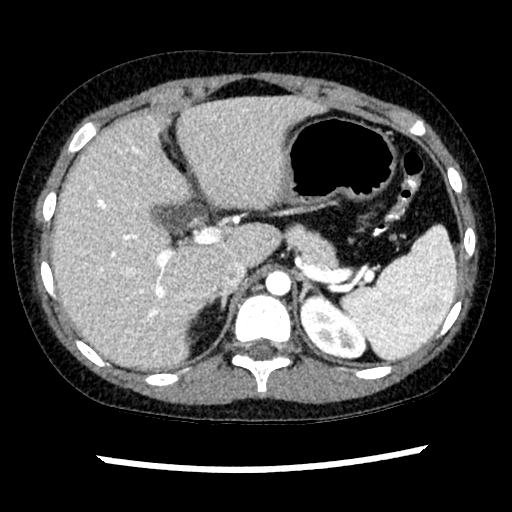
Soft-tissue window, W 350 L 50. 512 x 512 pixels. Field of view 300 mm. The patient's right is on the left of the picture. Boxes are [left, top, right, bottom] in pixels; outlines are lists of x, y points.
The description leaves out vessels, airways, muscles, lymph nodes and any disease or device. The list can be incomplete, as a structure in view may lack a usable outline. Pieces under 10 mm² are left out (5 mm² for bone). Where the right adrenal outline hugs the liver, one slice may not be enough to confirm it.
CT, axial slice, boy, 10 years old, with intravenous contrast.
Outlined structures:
- Spinal canal: outline 259,337 268,338 271,340 273,344 272,354 265,359 253,358 248,352 248,346 250,342 253,339
- Liver: outline 149,114 173,116 171,123 159,133 159,144 189,182 193,192 192,199 170,206 155,205 151,210 153,223 171,238 176,248 216,244 247,222 271,224 280,231 282,239 266,260 245,273 235,289 217,288 207,297 186,331 187,359 161,367 128,369 113,364 99,353 68,314 54,275 53,236 64,185 87,146 118,122; outline 253,95 301,95 329,109 296,123 285,134 282,144 284,194 278,205 264,210 215,208 206,200 178,145 176,118 182,110 192,106
- Gallbladder: outline 195,200 201,201 208,211 209,217 204,223 175,234 163,230 156,224 153,217 155,208 172,208 178,204
- Spleen: outline 436,223 445,228 455,261 453,300 438,329 422,346 399,359 383,359 375,353 367,337 341,305 340,298 363,286 374,287 381,273 394,260 406,256 415,241
- Stomach: outline 327,116 364,122 382,131 391,141 397,155 395,170 391,181 379,195 359,202 336,198 317,206 291,199 288,153 294,134 303,125
- Pancreas: outline 290,222 298,222 309,226 326,237 338,251 338,267 321,267 304,261 298,257 290,249 285,238 286,228
- Large intestine: outline 407,148 417,151 425,161 425,169 421,176 419,187 401,217 382,233 372,237 371,232 374,226 385,215 398,197 399,189 403,181 403,172 400,161 401,154
- Right adrenal gland: [209, 289, 229, 310]
- Left adrenal gland: [294, 271, 316, 302]
- Left kidney: outline 313,295 330,301 351,320 365,339 366,345 362,354 355,358 343,358 326,353 313,343 306,333 300,318 302,305 305,300
- Bones: [41, 262, 53, 293]; [43, 193, 56, 220]; outline 88,123 90,123 93,126 95,134 79,149 73,151 70,150 69,147 75,134; [76, 341, 103, 365]; outline 162,373 175,375 177,379 165,385 154,385 146,380 148,377 152,375; outline 236,355 246,356 254,361 262,362 271,361 274,358 281,357 287,358 289,360 289,363 285,366 272,370 268,374 265,383 265,390 258,391 258,384 253,373 246,367 236,365 233,363 232,359; outline 255,296 271,297 284,307 289,319 289,336 287,339 279,342 267,337 259,337 247,341 238,339 236,335 236,321 240,308 248,299; outline 383,366 389,367 390,370 385,375 378,378 367,379 359,377 356,374 357,372 362,370; [410, 121, 424, 134]; [441, 302, 460, 333]; [448, 168, 461, 191]; [464, 228, 475, 254]
- Skin surface: outline 177,50 316,50 359,56 390,66 417,81 453,116 475,151 489,186 495,218 495,262 487,302 474,338 457,366 432,392 388,409 334,421 270,425 179,421 117,411 101,405 80,393 50,362 26,317 12,259 12,205 26,156 50,113 82,83 129,60